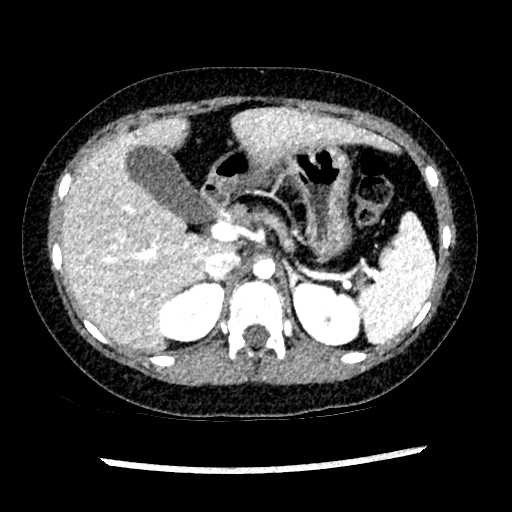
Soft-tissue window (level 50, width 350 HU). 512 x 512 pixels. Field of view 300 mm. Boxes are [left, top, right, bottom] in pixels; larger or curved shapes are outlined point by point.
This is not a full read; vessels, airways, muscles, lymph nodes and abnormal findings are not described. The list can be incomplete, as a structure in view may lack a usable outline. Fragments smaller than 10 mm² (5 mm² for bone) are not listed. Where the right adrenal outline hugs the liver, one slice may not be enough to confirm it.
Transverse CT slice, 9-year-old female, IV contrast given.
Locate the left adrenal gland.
Outline 282,258 284,258 298,274 308,279 297,280 293,285 291,293 288,283 287,269 281,259.
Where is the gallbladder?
Outline 140,143 153,144 165,150 178,164 194,189 212,206 216,216 202,223 184,221 130,183 124,175 123,157 130,146.
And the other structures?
Spinal canal: [245, 324, 267, 346]
Liver: outline 181,117 188,118 190,124 176,150 152,142 131,143 121,155 122,175 135,189 183,222 188,232 210,241 232,243 236,249 211,254 205,261 203,276 172,294 159,306 157,326 165,346 158,350 143,350 116,341 82,311 66,273 62,219 76,175 96,152 133,130; outline 254,108 286,109 351,124 385,138 395,144 400,152 360,143 317,143 261,160 243,147 232,129 232,119 238,112
Spleen: outline 406,212 416,215 431,246 435,258 433,283 427,299 408,324 390,340 375,344 367,337 357,297 380,278 381,251 398,231
Stomach: outline 324,144 340,148 350,165 347,213 352,240 343,251 332,257 319,257 310,247 305,231 306,206 284,170 267,188 247,186 229,191 208,179 213,164 235,148 243,149 256,160 270,161 300,148
Pancreas: outline 237,202 243,204 248,208 253,205 262,205 275,210 287,226 295,242 295,250 287,252 283,248 277,233 268,226 256,223 234,223 230,219 228,211 230,206; [355, 277, 364, 289]
Duodenum: outline 207,182 222,188 229,195 227,204 218,211 200,192 202,186
Large intestine: [355, 152, 392, 225]
Right adrenal gland: [207, 276, 224, 282]
Right kidney: outline 206,282 219,285 223,291 221,311 213,327 203,337 196,340 184,341 166,337 159,325 159,312 162,305 185,290
Left kidney: outline 301,283 327,286 336,294 345,294 353,300 359,314 359,330 354,339 341,345 330,345 314,339 305,330 294,309 292,297 294,289
Skeleton: [52, 244, 62, 268]; [58, 174, 71, 197]; [84, 320, 106, 342]; [151, 355, 174, 366]; outline 256,281 273,287 281,298 282,323 288,321 291,325 289,334 286,334 283,329 281,330 285,351 282,358 278,357 272,347 266,345 271,334 263,324 257,322 251,323 243,329 241,334 244,340 243,346 235,352 233,358 229,355 230,343 228,338 230,331 224,332 220,324 222,322 228,324 231,313 230,300 234,291 245,283; [341, 352, 365, 363]; [412, 302, 430, 326]; [425, 167, 437, 186]; [442, 226, 450, 247]
Outer skin contour: outline 210,66 312,68 369,82 417,113 461,167 471,191 477,221 477,257 471,287 459,316 439,346 419,368 386,394 360,405 281,419 185,419 139,407 103,388 70,359 42,321 24,273 22,222 30,188 43,161 80,118 122,88 151,76